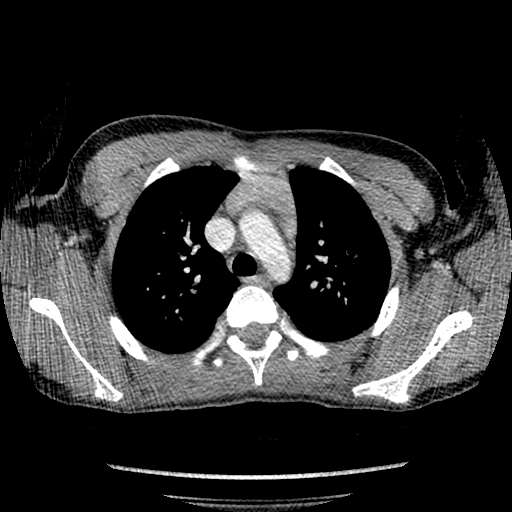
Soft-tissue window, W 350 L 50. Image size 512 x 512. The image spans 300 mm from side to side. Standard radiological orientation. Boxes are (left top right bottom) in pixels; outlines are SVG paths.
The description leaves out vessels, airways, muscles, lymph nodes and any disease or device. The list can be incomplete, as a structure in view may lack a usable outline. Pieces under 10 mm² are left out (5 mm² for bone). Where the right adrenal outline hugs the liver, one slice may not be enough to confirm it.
CT, axial slice, male, 12 years old, with intravenous and oral contrast.
Outlined structures:
- Right lung: outline M192 168H219L237 177L203 225L207 245L223 259L237 284L227 304L215 317L209 334L198 345L183 351H163L139 339L126 324L114 292V257L128 217L143 193L162 178Z with a hole M189 219L192 221L190 236L195 243L202 245L195 256L189 255V249L181 240Z with a hole M177 251L186 253L188 260L182 262Z with a hole M196 273L202 275V281L194 295L188 289Z with a hole M176 307L180 308L184 319L182 323L173 312Z
- Thymus: outline M245 172L274 176L288 183L295 211L296 232L294 236L287 238L275 215L263 205L252 204L233 215L228 213L225 199L239 183Z
- Spinal canal: (242 322 267 347)
- Esophagus: (254 277 270 287)
- Left lung: outline M297 168L326 172L349 185L369 211L389 255L387 287L377 315L369 325L343 339L323 340L307 335L274 296L278 287L292 279L296 269L298 209L290 175Z with a hole M314 253L327 254L328 262L325 265L318 262L313 258Z with a hole M326 275L334 279L332 287L320 292Z with a hole M315 278L320 283L315 290H310L308 285Z
- Bones: outline M32 298L47 299L55 304L62 318L66 333L80 356L103 378L108 381L113 388L122 395L121 397L117 400H107L102 399L95 394L96 390L93 386L94 377L91 372L75 354L59 325L49 316L34 310L30 306L29 301Z; outline M113 317L118 319L123 324L137 342L146 359H139L134 357L119 342L112 330L110 323V320Z; outline M168 158H170L177 165L178 169L167 172L146 184L151 173Z; outline M214 342L217 343L206 351L201 358L197 357V355L201 351H204Z; (213 358 221 366); (227 286 277 327); outline M272 331H276L281 336V338L277 345L270 352L265 361L261 373V383L257 384L255 382L254 373L251 366L237 352L232 349L227 340L230 336L234 335L245 345V350L260 351L266 346L265 342Z; (235 157 250 169); outline M290 330H293L302 337L323 346L326 349L325 353L316 357L311 354H308L307 350L287 333Z; (288 350 297 360); outline M326 158H329L337 164L352 181L350 182L332 171L320 168V166Z; outline M459 311H466L472 317L471 325L451 335L435 355L410 379L405 390L407 399L396 402L379 394L363 393L369 389L368 387L359 389L357 391L358 395L353 391L357 386L386 378L407 369L425 351L439 324L447 316Z; outline M393 288H397L398 291V304L394 316L387 326L377 335H373L372 333L375 324L378 320L384 301L389 292Z
- Skin surface: outline M58 100L65 105V116L59 144L41 179L46 189L59 185L72 155L88 136L102 126L129 116L173 114L248 130L323 128L384 136L421 154L440 173L454 197L459 193L454 170L456 133L459 124L468 120L478 131L493 161L510 212L511 229L510 299L495 345L480 377L459 395L405 412L337 409L311 403L252 402L151 413H115L67 405L48 397L37 387L25 366L1 300L0 239L1 213L22 153L44 113Z